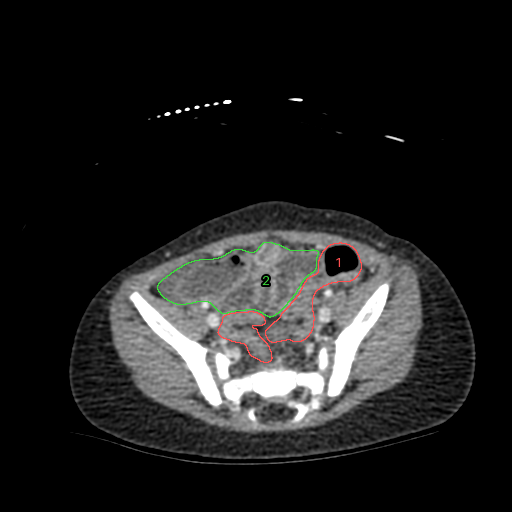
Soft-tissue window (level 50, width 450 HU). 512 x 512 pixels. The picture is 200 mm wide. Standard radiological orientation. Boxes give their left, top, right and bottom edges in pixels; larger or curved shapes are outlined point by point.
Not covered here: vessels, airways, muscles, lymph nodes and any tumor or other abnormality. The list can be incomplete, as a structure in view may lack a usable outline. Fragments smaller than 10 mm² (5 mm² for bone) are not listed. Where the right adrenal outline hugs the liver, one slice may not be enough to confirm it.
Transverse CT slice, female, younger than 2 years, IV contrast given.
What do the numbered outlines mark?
1: large bowel
2: small bowel
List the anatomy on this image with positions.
- Small bowel: outline (263, 242) (279, 244) (290, 250) (318, 251) (315, 270) (273, 316) (254, 309) (221, 313) (207, 301) (176, 304) (164, 298) (157, 289) (163, 278) (188, 262) (217, 258) (234, 249) (253, 252)
- Large bowel: outline (248, 311) (257, 312) (264, 317) (264, 324) (252, 326) (257, 329) (259, 335) (269, 346) (272, 358) (268, 362) (260, 361) (251, 356) (243, 343) (223, 338) (217, 332) (224, 315); outline (339, 242) (349, 244) (356, 250) (361, 262) (358, 275) (350, 281) (329, 283) (315, 292) (312, 299) (313, 327) (305, 339) (301, 341) (289, 339) (269, 341) (265, 330) (296, 297) (306, 279) (318, 271) (318, 260) (322, 251) (328, 245)
- Bone: outline (134, 292) (137, 292) (179, 332) (206, 348) (205, 362) (219, 392) (221, 399) (219, 404) (213, 405) (206, 399) (200, 391) (192, 372) (186, 365) (185, 360) (148, 325) (130, 298); left=215, top=352, right=230, bottom=379; outline (280, 369) (290, 370) (296, 373) (318, 373) (323, 378) (321, 393) (314, 395) (308, 387) (297, 384) (283, 396) (274, 395) (265, 397) (253, 390) (244, 391) (239, 397) (238, 403) (227, 398) (224, 393) (224, 384) (231, 380) (241, 379) (262, 371); left=290, top=398, right=318, bottom=421; left=319, top=348, right=327, bottom=370; outline (385, 283) (388, 286) (388, 291) (382, 311) (360, 341) (347, 379) (340, 392) (337, 395) (330, 396) (327, 392) (336, 352) (335, 341) (341, 332) (352, 322) (373, 293)
- Body surface (skin): outline (264, 200) (286, 200) (357, 214) (412, 242) (437, 264) (467, 313) (476, 349) (472, 386) (463, 404) (449, 419) (411, 439) (351, 455) (283, 464) (219, 465) (200, 463) (186, 455) (129, 443) (96, 428) (82, 415) (70, 391) (68, 365) (79, 320) (96, 292) (119, 270) (190, 228)